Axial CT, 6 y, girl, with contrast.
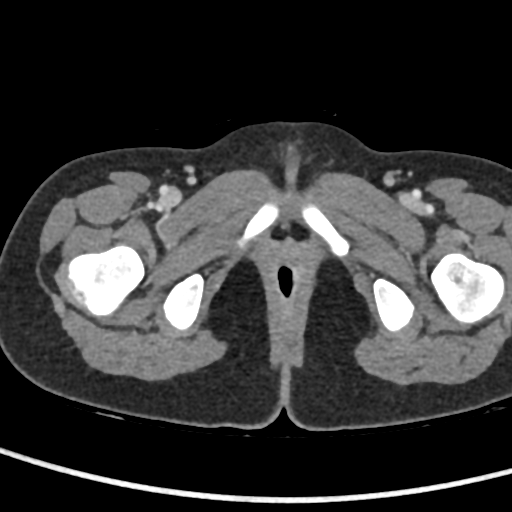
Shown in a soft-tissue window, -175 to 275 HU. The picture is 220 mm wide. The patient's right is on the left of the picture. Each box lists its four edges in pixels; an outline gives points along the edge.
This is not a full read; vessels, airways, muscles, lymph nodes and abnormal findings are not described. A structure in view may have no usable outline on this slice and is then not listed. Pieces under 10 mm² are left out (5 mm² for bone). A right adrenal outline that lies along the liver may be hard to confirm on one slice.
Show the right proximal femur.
Outline (117, 247) (127, 247) (135, 252) (141, 262) (143, 274) (139, 282) (113, 310) (97, 314) (81, 303) (70, 290) (67, 282) (70, 264) (78, 256) (100, 254).
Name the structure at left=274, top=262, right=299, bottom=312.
Rectum.
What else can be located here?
Left proximal femur: outline (453, 254) (460, 254) (472, 262) (492, 268) (502, 280) (502, 293) (497, 304) (488, 313) (474, 321) (463, 321) (457, 318) (446, 307) (431, 278) (439, 263) (446, 256)
Other bones: left=163, top=274, right=203, bottom=329; outline (266, 204) (271, 204) (277, 209) (276, 217) (267, 227) (252, 237) (244, 240) (240, 244) (250, 220); outline (309, 206) (313, 206) (318, 209) (337, 233) (346, 241) (348, 249) (345, 254) (336, 254) (332, 250) (330, 244) (309, 225) (303, 216) (303, 210); left=373, top=279, right=413, bottom=331
Skin surface: outline (263, 122) (322, 122) (341, 128) (382, 150) (456, 152) (510, 166) (510, 400) (438, 419) (369, 429) (312, 431) (284, 421) (247, 430) (204, 428) (108, 415) (42, 389) (1, 356) (1, 241) (32, 194) (53, 172) (72, 160) (97, 152) (138, 146) (196, 147) (238, 128)